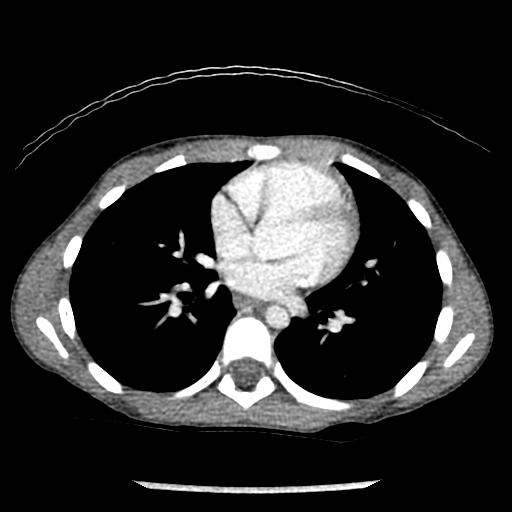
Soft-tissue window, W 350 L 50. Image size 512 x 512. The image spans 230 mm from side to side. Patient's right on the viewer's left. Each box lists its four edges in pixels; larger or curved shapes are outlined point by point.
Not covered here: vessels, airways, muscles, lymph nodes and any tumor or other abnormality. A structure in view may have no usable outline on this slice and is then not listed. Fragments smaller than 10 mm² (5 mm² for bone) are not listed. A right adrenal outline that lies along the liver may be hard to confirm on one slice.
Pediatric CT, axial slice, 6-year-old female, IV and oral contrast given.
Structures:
Right lung: outline (237, 162) (246, 165) (227, 178) (209, 199) (213, 253) (192, 251) (188, 254) (193, 248) (186, 242) (186, 234) (180, 227) (177, 230) (177, 247) (169, 252) (190, 269) (193, 261) (215, 274) (216, 277) (199, 294) (202, 302) (211, 300) (222, 286) (229, 293) (235, 312) (225, 326) (213, 361) (200, 377) (178, 389) (143, 389) (118, 380) (94, 358) (76, 326) (70, 282) (85, 237) (108, 207) (156, 174) (190, 164) with a hole (150, 237) (171, 247) (168, 250) (158, 248) (148, 240) with a hole (178, 281) (188, 281) (194, 288) (192, 294) (183, 292) (180, 295) (185, 302) (194, 295) (200, 297) (196, 301) (195, 312) (199, 318) (198, 326) (195, 328) (183, 316) (169, 318) (151, 334) (149, 330) (167, 306) (161, 304) (145, 308) (133, 304) (153, 299) (158, 291) (165, 291); area 50.2 cm²
Heart: outline (272, 163) (309, 164) (331, 175) (347, 194) (353, 208) (355, 239) (347, 260) (328, 279) (290, 296) (264, 298) (237, 291) (221, 278) (216, 266) (211, 204) (227, 182) (252, 167); area 32.3 cm²
Esophagus: left=232, top=290, right=260, bottom=309
Vertebral canal: left=233, top=359, right=259, bottom=387
Left lung: outline (340, 165) (378, 180) (403, 201) (427, 235) (441, 282) (433, 334) (422, 354) (390, 387) (365, 397) (329, 397) (310, 391) (286, 372) (275, 348) (276, 339) (294, 319) (306, 322) (315, 319) (322, 311) (320, 308) (312, 312) (308, 298) (346, 269) (362, 238) (360, 208) (354, 189) (339, 169) with a hole (369, 257) (378, 258) (380, 278) (361, 266) with a hole (364, 273) (370, 282) (365, 287) (355, 283) (344, 289) (352, 277) (359, 279) with a hole (337, 307) (343, 307) (357, 321) (345, 326) (338, 334) (331, 334) (320, 347) (317, 341) (322, 332) (315, 327) (316, 323) (323, 322); area 41.0 cm²
Bone: outline (39, 317) (44, 318) (51, 324) (58, 340) (67, 353) (66, 357) (63, 357) (60, 354) (53, 342) (38, 327) (36, 320); left=58, top=299, right=74, bottom=336; left=63, top=237, right=81, bottom=266; left=89, top=364, right=119, bottom=392; left=99, top=186, right=123, bottom=207; left=156, top=155, right=185, bottom=171; outline (215, 362) (217, 362) (219, 366) (219, 373) (214, 379) (201, 389) (193, 393) (182, 396) (179, 394) (201, 379) (212, 368); outline (225, 375) (228, 375) (231, 378) (234, 385) (234, 389) (239, 392) (255, 391) (258, 383) (264, 377) (269, 378) (273, 384) (273, 389) (267, 395) (245, 408) (219, 389) (219, 384); left=223, top=317, right=270, bottom=365; left=248, top=145, right=279, bottom=159; outline (277, 363) (279, 364) (286, 376) (302, 389) (316, 396) (336, 401) (343, 405) (338, 409) (328, 409) (311, 406) (299, 401) (275, 375) (275, 365); left=342, top=154, right=378, bottom=177; left=396, top=363, right=425, bottom=395; left=409, top=200, right=430, bottom=226; left=435, top=308, right=452, bottom=341; left=437, top=252, right=452, bottom=282; left=444, top=333, right=474, bottom=366
Body surface (skin): outline (200, 134) (338, 136) (384, 154) (415, 175) (449, 220) (479, 273) (489, 299) (493, 335) (489, 351) (476, 372) (447, 395) (408, 413) (372, 423) (339, 425) (308, 434) (288, 435) (251, 429) (201, 429) (145, 423) (111, 409) (36, 363) (18, 341) (10, 315) (12, 292) (29, 257) (98, 178) (120, 158) (163, 140)